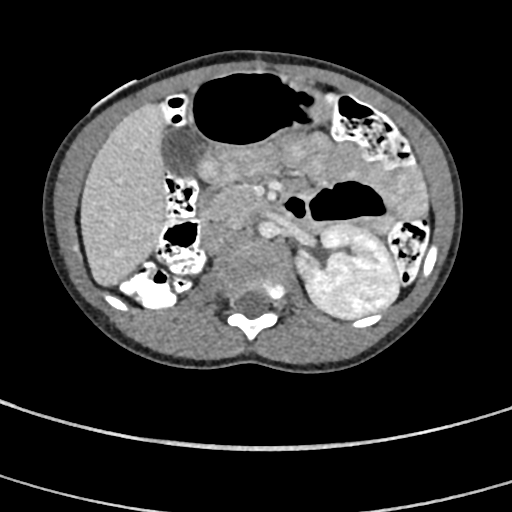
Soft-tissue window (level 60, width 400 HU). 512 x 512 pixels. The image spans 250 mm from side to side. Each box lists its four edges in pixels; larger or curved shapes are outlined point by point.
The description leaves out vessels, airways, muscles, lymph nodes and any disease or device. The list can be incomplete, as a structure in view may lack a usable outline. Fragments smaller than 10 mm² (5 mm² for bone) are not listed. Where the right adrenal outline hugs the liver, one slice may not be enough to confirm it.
Pediatric CT, axial slice, 4 y, boy, with contrast.
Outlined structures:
[{"structure": "spinal canal", "location": ["left=237, top=287, right=269, bottom=317"]},
{"structure": "liver", "location": ["outline (150, 103) (159, 107) (164, 122) (158, 145) (162, 167) (163, 225) (142, 261) (117, 283) (103, 286) (92, 275) (82, 238) (84, 187) (94, 160) (113, 130) (129, 115)"], "area": "26.7 cm²"},
{"structure": "gallbladder", "location": ["left=161, top=128, right=201, bottom=175"], "area": "3.7 cm²"},
{"structure": "stomach", "location": ["outline (244, 70) (275, 72) (319, 91) (329, 105) (328, 125) (319, 129) (291, 130) (246, 148) (222, 146) (205, 139) (188, 118) (192, 87) (210, 76)"], "area": "20.3 cm²"},
{"structure": "pancreas", "location": ["left=210, top=185, right=263, bottom=215"], "area": "2.9 cm²"},
{"structure": "duodenum", "location": ["left=200, top=209, right=225, bottom=254"], "area": "2.3 cm²"},
{"structure": "small intestine", "location": ["outline (312, 131) (322, 132) (337, 145) (348, 142) (355, 145) (359, 157) (366, 164) (379, 164) (387, 173) (418, 167) (427, 191) (427, 215) (401, 218) (382, 234) (350, 221) (328, 223) (317, 232) (311, 232) (277, 209) (286, 192) (284, 183) (277, 176) (268, 174) (251, 183) (215, 185) (198, 173) (202, 157) (210, 145) (228, 150) (250, 150) (292, 132)"], "area": "32.0 cm²"},
{"structure": "large intestine", "location": ["outline (164, 170) (179, 177) (193, 176) (199, 182) (194, 215) (200, 221) (200, 243) (207, 260) (201, 273) (189, 278) (192, 287) (180, 293) (174, 304) (163, 309) (152, 309) (123, 293) (119, 285) (146, 259) (163, 232) (166, 217)", "left=160, top=94, right=187, bottom=126", "outline (329, 91) (338, 94) (347, 93) (385, 113) (408, 140) (415, 164) (388, 171) (378, 161) (366, 161) (355, 142) (346, 139) (336, 141) (331, 135) (332, 112) (326, 96)", "left=388, top=218, right=430, bottom=287"], "area": "30.7 cm²"},
{"structure": "left kidney", "location": ["outline (336, 223) (363, 228) (377, 237) (388, 250) (398, 275) (398, 293) (386, 308) (356, 319) (341, 319) (320, 309) (308, 295) (294, 257) (301, 256) (324, 269) (330, 251) (335, 247) (326, 243) (320, 235) (323, 229)"], "area": "16.2 cm²"},
{"structure": "bones", "location": ["left=106, top=296, right=126, bottom=310", "outline (235, 313) (240, 313) (249, 320) (258, 318) (265, 313) (270, 313) (276, 316) (276, 321) (272, 325) (262, 328) (254, 337) (250, 339) (238, 326) (233, 326) (228, 323) (228, 318)", "left=264, top=284, right=283, bottom=298", "left=353, top=315, right=380, bottom=327", "left=425, top=247, right=436, bottom=275"]},
{"structure": "skin surface", "location": ["outline (232, 50) (282, 52) (317, 58) (381, 84) (409, 102) (432, 124) (455, 163) (461, 188) (462, 219) (459, 244) (449, 274) (426, 311) (400, 338) (357, 365) (331, 372) (296, 373) (248, 364) (189, 369) (151, 361) (122, 347) (91, 322) (64, 287) (50, 258) (42, 216) (44, 185) (54, 155) (70, 130) (100, 99) (128, 82) (186, 60)"]}]